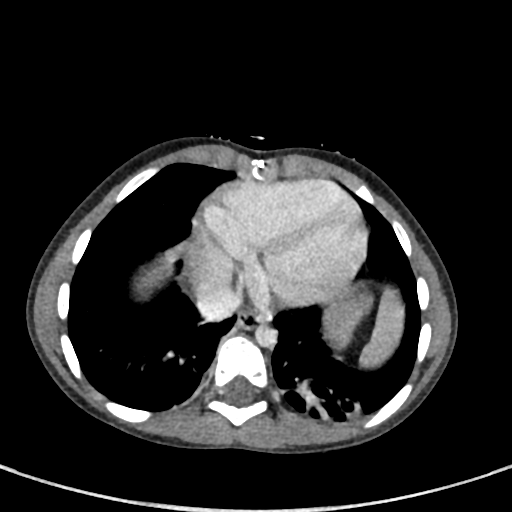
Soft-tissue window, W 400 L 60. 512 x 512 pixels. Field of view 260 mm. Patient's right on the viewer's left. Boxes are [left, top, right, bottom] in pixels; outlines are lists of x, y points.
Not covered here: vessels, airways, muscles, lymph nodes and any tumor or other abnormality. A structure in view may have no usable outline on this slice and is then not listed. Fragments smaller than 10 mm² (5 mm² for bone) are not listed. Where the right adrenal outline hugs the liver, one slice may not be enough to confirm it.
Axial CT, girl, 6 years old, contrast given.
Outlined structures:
[{"structure": "spinal canal", "location": ["outline 236,377 242,377 247,379 253,387 253,397 251,401 247,405 240,407 235,407 228,403 225,397 226,385"]},
{"structure": "right lung", "location": ["outline 173,164 206,166 231,176 197,202 189,217 188,229 180,239 175,242 166,239 162,244 154,244 125,268 116,287 117,302 135,313 154,308 171,296 182,296 190,304 197,328 232,321 231,326 213,340 215,351 205,369 199,371 193,365 191,367 191,371 199,375 199,381 187,397 179,402 173,400 164,409 140,409 111,399 86,376 68,329 70,288 90,239 102,221 135,190 with a hole 170,347 176,352 194,353 197,357 180,368 171,360 162,364 159,359 with a hole 144,353 148,362 141,373 139,365"]},
{"structure": "left lung", "location": ["outline 364,203 372,206 391,227 413,275 419,307 419,334 411,370 390,398 367,412 362,406 362,399 354,393 340,397 326,385 328,397 318,395 312,387 317,380 310,375 296,375 293,385 282,387 272,366 272,355 280,337 275,321 301,318 312,313 318,315 314,332 327,349 327,357 353,377 383,375 400,350 408,317 406,299 400,284 370,262 372,226 364,212"]},
{"structure": "heart", "location": ["outline 294,179 326,180 351,197 365,229 365,252 356,272 331,294 302,305 255,309 225,307 206,300 194,282 189,255 191,226 198,208 211,193 225,185"]},
{"structure": "esophagus", "location": ["outline 245,310 253,310 262,313 264,317 263,323 259,327 254,329 245,329 240,327 238,325 238,315 240,312"]},
{"structure": "liver", "location": ["outline 159,253 167,256 173,262 174,278 169,285 145,303 135,303 128,293 130,278 139,265", "outline 354,281 361,282 371,288 375,298 370,312 357,326 348,349 344,353 338,354 331,349 322,334 322,309 319,304"]},
{"structure": "spleen", "location": ["outline 387,286 391,286 397,290 403,304 404,317 401,336 395,349 385,361 377,367 364,369 358,365 360,353 372,336 382,291"]},
{"structure": "skeleton", "location": ["[58, 284, 69, 317]", "outline 64,336 68,338 75,353 79,366 78,375 75,375 72,372 62,350 62,338", "[72, 231, 89, 262]", "outline 109,403 118,404 136,410 141,410 146,412 148,415 142,421 127,421 112,413 107,407", "outline 150,169 154,172 147,179 123,198 118,199 119,193 130,180 140,173", "outline 212,402 222,402 236,408 245,408 259,402 263,402 265,404 265,408 261,412 236,425 221,413 211,408 210,404", "outline 235,337 244,338 254,345 261,354 265,367 265,383 263,385 255,385 241,374 235,375 222,385 217,384 216,366 220,348 227,340", "[357, 186, 372, 201]", "outline 406,386 408,386 410,390 402,404 394,412 379,423 370,426 368,425 370,420", "[394, 223, 411, 253]", "[418, 279, 428, 308]", "[418, 325, 431, 359]"]},
{"structure": "outer skin contour", "location": ["outline 197,136 221,138 260,148 319,148 348,156 384,181 426,233 447,271 455,295 455,342 443,372 427,396 405,419 384,434 356,447 312,455 280,456 242,449 176,449 126,433 91,415 64,393 44,367 28,331 26,302 32,277 48,244 90,192 127,160 162,142"]}]